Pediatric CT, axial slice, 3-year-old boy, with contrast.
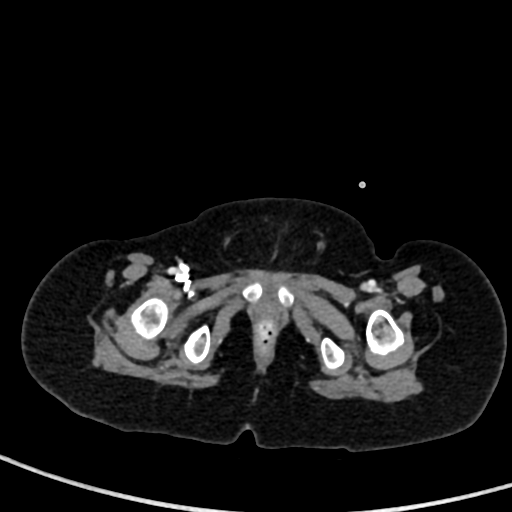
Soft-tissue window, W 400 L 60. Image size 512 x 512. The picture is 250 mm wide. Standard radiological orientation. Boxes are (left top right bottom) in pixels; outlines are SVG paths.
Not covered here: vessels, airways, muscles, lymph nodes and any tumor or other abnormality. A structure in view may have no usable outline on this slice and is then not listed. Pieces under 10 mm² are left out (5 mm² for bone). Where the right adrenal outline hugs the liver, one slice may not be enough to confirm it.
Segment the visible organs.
Right proximal femur at (131 297 168 339); about 2.9 cm² on this slice. Rectum at (254 320 276 344); about 1.1 cm² on this slice. Prostate at (255 298 278 319). Left proximal femur: (365 309 404 355); about 3.2 cm² on this slice. Other bones at (184 326 209 363); (243 283 261 300); (278 287 293 306); (321 338 344 368). Outer skin contour at outline M263 197L307 199L338 208L352 216L384 252L413 240H434L458 249L477 264L497 294L509 327L510 344L497 385L473 423L442 439L378 451L269 449L250 439L216 445L125 432L97 423L68 409L32 377L21 348L24 314L34 290L62 257L88 242L149 234L225 202Z.